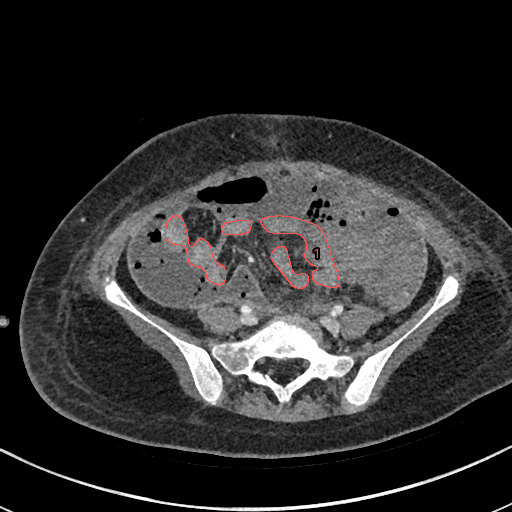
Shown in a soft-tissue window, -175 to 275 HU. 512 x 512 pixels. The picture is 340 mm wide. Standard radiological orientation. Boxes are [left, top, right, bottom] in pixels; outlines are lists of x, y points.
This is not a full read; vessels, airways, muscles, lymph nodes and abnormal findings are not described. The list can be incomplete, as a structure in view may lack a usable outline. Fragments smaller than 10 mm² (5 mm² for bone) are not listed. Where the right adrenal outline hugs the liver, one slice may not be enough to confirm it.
Transverse CT slice, 13-year-old boy, with contrast.
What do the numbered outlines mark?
1: small bowel
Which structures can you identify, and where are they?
Small bowel: outline 174,215 180,216 183,220 190,246 192,246 199,238 202,238 208,242 211,247 213,258 225,269 225,280 222,284 220,285 209,281 206,278 205,272 200,267 190,264 188,262 187,253 184,246 174,244 166,240 166,223; outline 236,220 249,220 251,222 249,231 242,234 225,234 222,232 221,227 224,223; outline 277,215 299,218 311,222 321,229 337,271 339,279 338,286 328,287 316,283 312,279 312,271 317,267 305,259 306,243 299,234 273,233 267,231 262,226 260,222 262,218; outline 278,246 284,246 286,248 291,268 296,274 307,274 308,282 304,287 297,288 292,286 272,261 270,256 271,253
Bone: outline 112,281 115,282 128,301 141,314 178,339 193,344 207,353 221,379 221,390 214,403 205,399 200,393 186,358 169,336 155,325 107,298 105,288; outline 276,321 304,330 326,353 338,357 346,356 353,362 343,375 329,375 325,379 311,377 295,389 287,400 280,401 268,385 257,383 245,373 230,373 213,354 214,346 247,340 with a hole 263,355 280,358 303,357 310,365 303,374 283,389 268,376 264,378 251,371 254,361; outline 450,276 457,282 457,291 455,295 432,312 392,350 381,368 367,399 363,403 356,405 348,401 345,394 356,378 364,362 369,357 392,345 414,327 434,305 444,282
Body surface (skin): outline 230,112 316,114 360,124 426,157 509,222 511,384 425,429 362,449 295,459 221,457 150,447 94,431 55,411 30,380 17,328 26,288 44,246 71,209 143,139 198,118